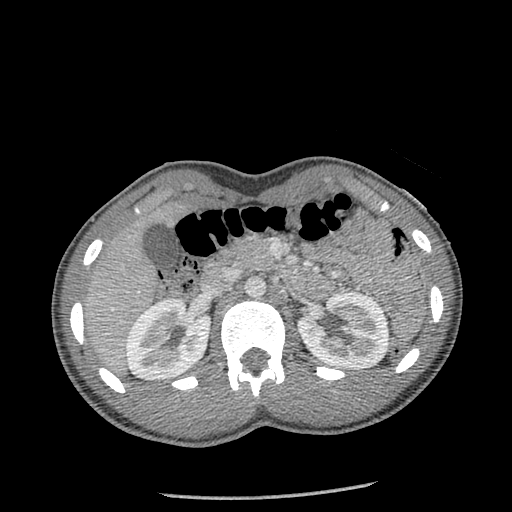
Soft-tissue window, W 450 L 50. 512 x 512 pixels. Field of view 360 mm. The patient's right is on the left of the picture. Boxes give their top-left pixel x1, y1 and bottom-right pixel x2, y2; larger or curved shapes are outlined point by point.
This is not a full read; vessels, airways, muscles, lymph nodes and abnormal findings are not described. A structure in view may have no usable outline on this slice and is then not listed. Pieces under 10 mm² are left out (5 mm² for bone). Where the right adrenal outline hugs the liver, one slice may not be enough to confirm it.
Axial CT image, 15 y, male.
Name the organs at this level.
Vertebral canal, liver, gallbladder, pancreas, duodenum, small bowel, large bowel, right kidney and left kidney.
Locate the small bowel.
Outline [357, 207, 394, 225, 412, 248, 423, 270, 427, 308, 419, 329, 409, 340, 394, 334, 382, 304, 362, 289, 342, 289, 318, 302, 300, 295, 289, 283, 289, 278, 302, 266, 300, 244, 315, 245, 334, 237, 348, 225].
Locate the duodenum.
At x1=202 y1=250 x2=233 y2=270.
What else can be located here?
- Vertebral canal: x1=242 y1=349 x2=266 y2=369
- Liver: outline [169, 201, 181, 201, 188, 209, 172, 223, 152, 220, 139, 232, 141, 253, 155, 268, 153, 296, 125, 334, 123, 353, 127, 372, 119, 375, 98, 357, 88, 336, 84, 315, 88, 281, 102, 251, 119, 231]
- Gallbladder: x1=141 y1=222 x2=178 y2=268
- Pancreas: x1=235 y1=240 x2=273 y2=271
- Large bowel: outline [333, 190, 350, 194, 354, 207, 346, 224, 331, 236, 317, 242, 305, 242, 290, 233, 244, 237, 201, 260, 197, 292, 191, 299, 178, 296, 155, 298, 158, 273, 170, 270, 180, 259, 180, 244, 174, 224, 187, 213, 212, 206, 293, 204]; x1=388 y1=339 x2=408 y2=361
- Right kidney: outline [170, 298, 177, 298, 185, 303, 184, 316, 189, 320, 203, 315, 210, 317, 205, 351, 193, 365, 175, 377, 163, 380, 138, 378, 132, 374, 127, 362, 128, 335, 141, 314, 156, 303]
- Left kidney: outline [345, 292, 370, 296, 379, 305, 387, 321, 388, 342, 385, 354, 377, 364, 368, 368, 344, 369, 323, 363, 309, 352, 297, 327, 298, 319, 306, 316, 317, 322, 328, 336, 337, 336, 345, 324, 326, 309, 326, 302, 330, 297]
- Bone: x1=70 y1=304 x2=83 y2=342; x1=84 y1=240 x2=101 y2=264; outline [102, 368, 108, 370, 119, 379, 124, 388, 123, 392, 116, 391, 102, 379, 100, 376, 100, 370]; x1=173 y1=376 x2=197 y2=390; outline [248, 301, 270, 305, 279, 314, 284, 328, 281, 352, 283, 380, 277, 383, 273, 379, 265, 379, 256, 395, 245, 380, 241, 381, 236, 389, 230, 386, 228, 359, 222, 345, 222, 321, 225, 313, 236, 304] with a hole [253, 346, 265, 350, 270, 355, 267, 368, 256, 378, 245, 373, 240, 363, 242, 354]; x1=316 y1=366 x2=343 y2=380; outline [415, 348, 419, 352, 416, 360, 405, 370, 397, 371, 396, 367, 401, 360, 408, 352]; outline [415, 230, 422, 232, 428, 239, 430, 244, 430, 248, 428, 251, 419, 246, 415, 242, 412, 235, 412, 233]; x1=430 y1=287 x2=443 y2=321
- Body surface (skin): outline [312, 156, 348, 160, 382, 176, 416, 198, 447, 238, 461, 277, 461, 316, 453, 346, 436, 375, 414, 399, 389, 417, 360, 429, 333, 435, 260, 427, 219, 445, 179, 447, 132, 435, 107, 421, 88, 404, 68, 377, 58, 355, 52, 328, 52, 292, 56, 272, 80, 228, 128, 185, 168, 162, 203, 160, 257, 174]